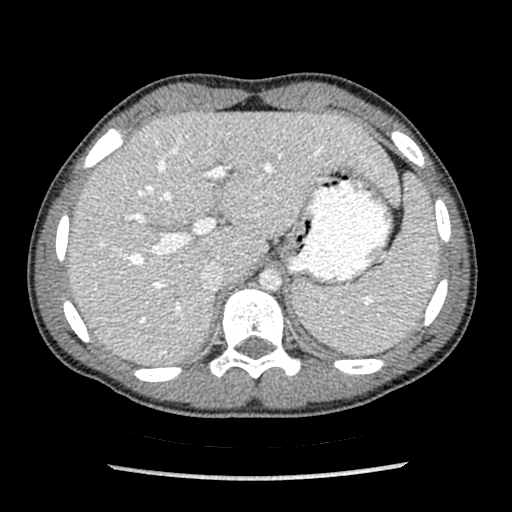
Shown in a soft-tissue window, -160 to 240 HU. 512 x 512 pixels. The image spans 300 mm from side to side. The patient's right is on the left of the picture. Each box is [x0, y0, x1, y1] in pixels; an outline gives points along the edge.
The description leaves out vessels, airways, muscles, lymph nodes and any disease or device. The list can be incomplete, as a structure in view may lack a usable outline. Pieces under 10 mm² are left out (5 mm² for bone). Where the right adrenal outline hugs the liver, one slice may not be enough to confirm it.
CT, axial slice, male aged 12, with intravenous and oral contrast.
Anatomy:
The liver is at outline 192,112 308,112 351,120 372,137 392,162 399,181 401,201 397,207 392,206 376,184 355,169 346,166 323,169 316,176 293,225 281,236 266,240 268,246 261,264 245,280 237,285 226,283 226,267 214,258 201,268 198,275 200,287 215,292 202,347 177,365 149,366 111,352 84,320 69,280 70,228 80,196 92,172 102,161 151,122 172,114. Spinal canal: [241, 336, 268, 358]. The stomach is at outline 333,168 346,168 365,176 389,206 394,225 384,250 356,278 320,282 308,268 288,270 276,248 293,230 318,175. Spleen: outline 406,172 418,178 433,206 439,247 433,289 414,328 392,347 369,355 338,351 317,340 302,325 290,301 290,287 300,277 321,284 354,282 369,268 381,264 402,224 402,177. Bones at [55, 215, 69, 260]; outline 66,301 68,301 75,308 85,325 89,338 87,341 84,341 79,337 68,322 63,308 64,303; outline 111,129 114,129 120,135 122,141 121,145 93,165 88,167 85,166 86,157 91,149 97,141; [135, 367, 180, 382]; outline 247,289 271,296 278,305 283,324 281,347 291,359 299,362 299,369 294,374 288,375 278,366 269,367 255,378 239,366 230,366 219,376 212,372 210,363 218,359 228,348 223,328 225,307 234,294 with a hole 251,334 269,340 277,348 256,360 236,352 233,347; [334, 359, 382, 374]; outline 396,131 407,136 418,147 423,157 423,163 421,165 409,159 395,144 392,139 392,134; outline 443,280 445,280 447,283 447,290 442,306 432,321 426,325 426,308 436,288; [435, 200, 450, 241]. Skin surface: outline 195,72 237,78 267,78 294,72 333,74 381,96 420,132 446,168 463,201 477,261 477,289 471,317 456,346 437,366 407,385 343,411 309,417 212,419 176,415 141,405 72,370 50,350 32,314 26,267 34,223 52,180 87,133 119,102 161,78.